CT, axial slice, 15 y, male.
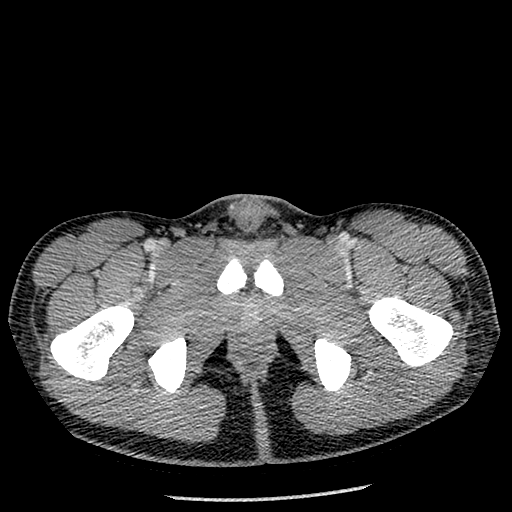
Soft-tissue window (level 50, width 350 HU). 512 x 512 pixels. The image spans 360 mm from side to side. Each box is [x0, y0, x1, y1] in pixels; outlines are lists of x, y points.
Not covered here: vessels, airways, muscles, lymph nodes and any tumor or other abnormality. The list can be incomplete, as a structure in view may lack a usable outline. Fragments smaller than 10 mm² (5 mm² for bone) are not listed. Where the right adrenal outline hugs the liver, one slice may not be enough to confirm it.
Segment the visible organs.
Rectum: [238, 327, 266, 360]
Prostate: [236, 293, 266, 325]
Right proximal femur: outline 111,307 124,308 131,313 133,319 131,330 109,356 106,371 101,377 90,380 75,376 55,359 51,351 53,340
Left proximal femur: outline 385,298 406,302 445,320 450,325 449,339 434,358 419,365 405,362 397,348 374,326 369,316 370,310 377,302
Other bones: [149, 338, 185, 392]; [218, 259, 246, 293]; [254, 260, 283, 295]; [314, 339, 350, 391]
Skin surface: outline 232,194 273,196 314,214 329,214 372,202 403,204 428,210 454,224 472,243 485,266 498,323 491,355 465,401 442,418 366,451 323,461 241,469 200,469 141,461 107,451 74,435 37,388 10,326 12,290 27,254 45,233 73,218 116,210 177,218